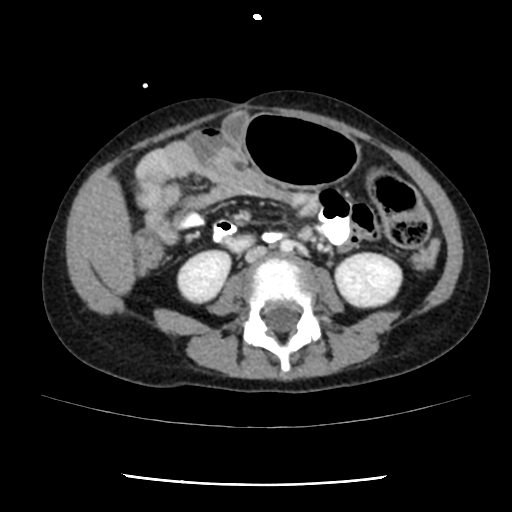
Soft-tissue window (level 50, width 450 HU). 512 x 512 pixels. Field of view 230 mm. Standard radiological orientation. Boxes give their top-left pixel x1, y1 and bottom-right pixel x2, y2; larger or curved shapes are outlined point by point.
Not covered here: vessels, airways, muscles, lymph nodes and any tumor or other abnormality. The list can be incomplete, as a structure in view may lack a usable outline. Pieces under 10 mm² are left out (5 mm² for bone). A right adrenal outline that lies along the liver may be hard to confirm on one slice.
Axial CT, girl aged 3, with intravenous contrast.
Outlined structures:
| Label | Position |
|---|---|
| Liver | outline [110, 176, 115, 178, 119, 186, 127, 216, 133, 281, 131, 289, 125, 295, 113, 291, 99, 277, 92, 265, 88, 249, 87, 226, 92, 203, 99, 188] |
| Large bowel | x1=131 y1=228 x2=165 y2=276; outline [261, 112, 304, 118, 349, 135, 359, 148, 355, 170, 334, 183, 307, 189, 283, 187, 267, 180, 252, 165, 244, 146, 248, 121]; outline [373, 168, 392, 171, 412, 185, 423, 198, 431, 220, 431, 236, 440, 240, 439, 258, 432, 269, 416, 270, 409, 262, 411, 254, 406, 249, 393, 245, 384, 235, 381, 219, 366, 186, 368, 174] |
| Small bowel | outline [241, 110, 249, 112, 242, 133, 243, 152, 260, 178, 285, 190, 333, 187, 347, 199, 364, 202, 377, 218, 382, 239, 362, 239, 353, 249, 337, 254, 318, 231, 307, 241, 298, 239, 302, 226, 319, 224, 319, 219, 301, 218, 288, 204, 244, 194, 202, 207, 198, 212, 206, 223, 182, 230, 176, 244, 165, 244, 144, 223, 137, 208, 132, 181, 136, 163, 146, 152, 200, 126, 218, 127, 222, 116] with a hole [191, 173, 212, 181, 209, 193, 184, 195, 180, 184, 165, 182] with a hole [173, 203, 179, 203, 182, 208, 169, 221, 165, 213]; outline [220, 218, 225, 218, 234, 223, 240, 232, 255, 232, 258, 237, 257, 242, 254, 245, 247, 247, 240, 255, 232, 253, 220, 244, 214, 242, 212, 240, 212, 226]; x1=260 y1=231 x2=292 y2=243 |
| Right kidney | x1=176 y1=249 x2=231 y2=304 |
| Left kidney | outline [362, 251, 375, 251, 384, 254, 394, 260, 401, 268, 403, 276, 401, 287, 396, 296, 383, 306, 369, 309, 354, 307, 341, 297, 336, 288, 335, 266, 345, 257] |
| Bone | outline [273, 259, 284, 260, 299, 270, 296, 274, 299, 290, 309, 295, 311, 312, 320, 332, 317, 339, 312, 339, 288, 354, 289, 369, 286, 371, 282, 369, 280, 358, 276, 354, 264, 347, 248, 343, 244, 339, 244, 326, 249, 319, 250, 300, 255, 291, 254, 276, 262, 264] with a hole [270, 300, 293, 302, 301, 309, 302, 314, 297, 324, 298, 331, 285, 348, 276, 345, 263, 331, 265, 327, 261, 321, 261, 309] |
| Body surface (skin) | outline [278, 91, 312, 92, 357, 108, 420, 151, 459, 191, 477, 220, 489, 260, 485, 302, 468, 333, 439, 357, 411, 371, 348, 387, 299, 393, 154, 387, 107, 374, 75, 356, 49, 321, 44, 305, 42, 272, 53, 220, 83, 167, 126, 127, 169, 104, 197, 98, 245, 100] |